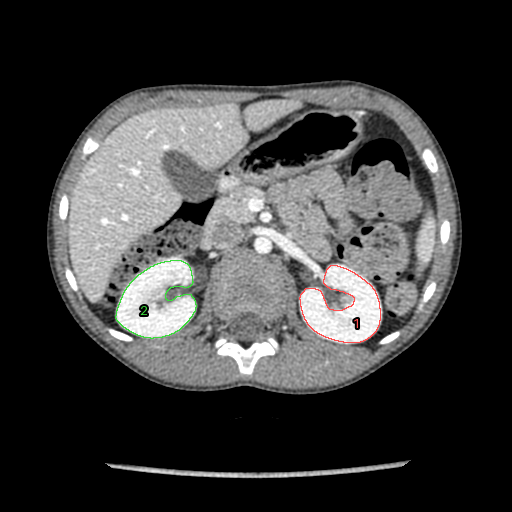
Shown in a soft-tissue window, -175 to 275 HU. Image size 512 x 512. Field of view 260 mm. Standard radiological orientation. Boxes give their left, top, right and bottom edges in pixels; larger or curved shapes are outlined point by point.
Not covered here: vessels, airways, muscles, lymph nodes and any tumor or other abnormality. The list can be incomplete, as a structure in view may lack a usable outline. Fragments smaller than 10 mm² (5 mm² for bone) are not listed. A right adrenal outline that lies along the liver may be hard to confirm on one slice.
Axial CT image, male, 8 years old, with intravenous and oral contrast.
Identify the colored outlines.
1: left kidney
2: right kidney
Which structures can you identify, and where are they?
[{"structure": "liver", "location": ["outline (231, 104) (238, 108) (247, 140) (216, 165) (206, 165) (174, 146) (159, 152) (161, 175) (178, 204) (116, 253) (98, 297) (91, 299) (76, 277) (70, 247) (71, 199) (86, 163) (119, 126) (137, 116) (175, 106)", "outline (269, 100) (296, 100) (300, 101) (302, 104) (275, 120) (264, 129) (250, 129) (246, 122) (245, 109) (251, 104)"], "area": "area 43.1 cm²"},
{"structure": "large bowel", "location": ["outline (211, 195) (215, 195) (215, 203) (202, 227) (195, 251) (184, 257) (167, 257) (143, 265) (123, 285) (112, 305) (107, 310) (101, 309) (100, 299) (121, 253) (138, 238) (166, 220) (184, 201) (199, 201)", "outline (377, 135) (390, 135) (403, 143) (420, 194) (420, 214) (408, 228) (411, 237) (409, 265) (416, 285) (416, 300) (413, 310) (407, 315) (391, 313) (380, 288) (358, 269) (342, 261) (336, 252) (336, 241) (346, 227) (351, 211) (343, 164) (362, 142)"], "area": "area 38.0 cm²"},
{"structure": "right kidney", "location": ["outline (170, 260) (187, 263) (193, 282) (188, 287) (171, 287) (165, 297) (171, 300) (176, 296) (191, 294) (196, 304) (195, 311) (179, 330) (169, 335) (150, 338) (129, 331) (115, 318) (124, 290) (138, 274) (150, 266)"], "area": "area 11.7 cm²"},
{"structure": "gallbladder", "location": ["outline (174, 149) (180, 150) (190, 161) (213, 172) (214, 186) (212, 191) (203, 197) (189, 198) (178, 194) (173, 189) (162, 169) (161, 157) (165, 152)"], "area": "area 4.6 cm²"},
{"structure": "duodenum", "location": ["outline (227, 164) (229, 164) (234, 175) (243, 183) (235, 185) (230, 189) (229, 204) (227, 208) (219, 216) (214, 226) (211, 247) (205, 250) (201, 246) (202, 235) (208, 219) (220, 199) (220, 195) (217, 189) (217, 181) (221, 171)"], "area": "area 2.7 cm²"},
{"structure": "pancreas", "location": ["outline (238, 186) (250, 186) (264, 193) (263, 199) (252, 196) (249, 197) (246, 201) (247, 208) (255, 215) (255, 218) (251, 221) (237, 221) (233, 219) (229, 214) (232, 201) (232, 192)"], "area": "area 2.1 cm²"},
{"structure": "vertebral canal", "location": ["outline (242, 312) (255, 313) (260, 316) (263, 322) (263, 329) (261, 333) (250, 341) (241, 341) (238, 339) (232, 332) (230, 326) (231, 320)"]},
{"structure": "stomach", "location": ["outline (318, 107) (354, 112) (360, 117) (363, 133) (347, 156) (267, 185) (254, 185) (235, 172) (232, 160) (239, 154) (305, 111)"], "area": "area 15.8 cm²"},
{"structure": "small bowel", "location": ["outline (323, 167) (329, 167) (337, 174) (348, 207) (347, 215) (335, 224) (330, 234) (331, 257) (326, 262) (314, 258) (293, 238) (266, 194) (268, 187) (277, 182)"], "area": "area 12.6 cm²"},
{"structure": "left kidney", "location": ["outline (330, 265) (337, 265) (354, 272) (375, 290) (380, 308) (379, 325) (376, 331) (363, 341) (343, 342) (325, 337) (314, 331) (304, 319) (299, 297) (305, 288) (320, 290) (330, 309) (341, 310) (353, 303) (354, 298) (351, 295) (330, 289) (323, 283) (326, 269)"], "area": "area 10.6 cm²"},
{"structure": "spleen", "location": ["outline (427, 209) (430, 209) (434, 213) (436, 237) (431, 256) (424, 270) (422, 272) (419, 272) (417, 270) (415, 238) (417, 231) (424, 219) (425, 211)"], "area": "area 2.4 cm²"},
{"structure": "bone", "location": ["left=59, top=196, right=68, bottom=219", "left=66, top=269, right=77, bottom=290", "left=83, top=138, right=98, bottom=153", "left=109, top=329, right=131, bottom=341", "outline (269, 338) (273, 339) (277, 344) (277, 346) (274, 348) (275, 352) (272, 355) (261, 356) (255, 363) (253, 370) (250, 374) (241, 373) (237, 362) (231, 356) (223, 356) (217, 352) (219, 349) (216, 346) (216, 342) (221, 339) (224, 339) (227, 342) (237, 344) (244, 350) (247, 350) (255, 343) (267, 342)", "left=380, top=332, right=399, bottom=343", "left=422, top=149, right=437, bottom=172", "left=423, top=282, right=435, bottom=301", "left=440, top=221, right=450, bottom=243"]},
{"structure": "body surface (skin)", "location": ["outline (325, 80) (362, 82) (404, 101) (428, 126) (451, 170) (461, 215) (459, 262) (449, 293) (423, 334) (400, 354) (358, 381) (330, 391) (304, 394) (251, 387) (211, 391) (168, 387) (136, 373) (97, 344) (66, 307) (52, 275) (47, 248) (47, 219) (54, 184) (68, 153) (90, 121) (124, 94) (151, 86) (276, 85)"]}]